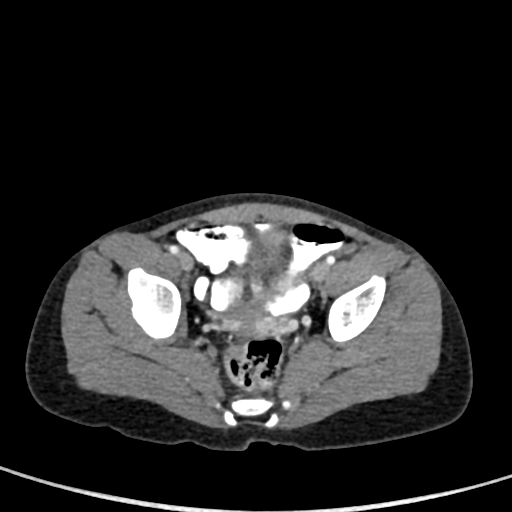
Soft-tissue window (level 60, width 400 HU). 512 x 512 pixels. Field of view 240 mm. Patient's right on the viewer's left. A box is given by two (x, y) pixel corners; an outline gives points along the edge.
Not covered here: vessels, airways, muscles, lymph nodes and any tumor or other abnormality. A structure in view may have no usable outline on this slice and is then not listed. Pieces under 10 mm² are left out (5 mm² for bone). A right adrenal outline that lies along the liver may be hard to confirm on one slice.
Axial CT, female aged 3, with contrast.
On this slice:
The large intestine is at outline (252, 220) (273, 222) (268, 229) (257, 231) (249, 245) (245, 266) (259, 276) (272, 276) (287, 267) (288, 229) (292, 224) (326, 222) (344, 232) (343, 245) (323, 254) (305, 271) (303, 279) (310, 286) (311, 294) (299, 309) (289, 315) (264, 315) (265, 302) (260, 297) (232, 303) (223, 311) (194, 297) (195, 280) (202, 275) (208, 278) (215, 276) (177, 241) (175, 231) (193, 222) (238, 224). The urinary bladder is at (225, 299)-(263, 318); (248, 226)-(287, 274). The rectum is at outline (265, 338) (273, 338) (282, 344) (279, 379) (271, 393) (248, 393) (237, 387) (229, 379) (224, 368) (222, 355) (225, 348) (231, 343). The uterus and cervix are at (222, 317)-(278, 339). Bones at outline (134, 268) (141, 268) (148, 274) (168, 280) (179, 293) (180, 313) (173, 332) (167, 337) (152, 337) (132, 314) (133, 304) (128, 293) (128, 274); (224, 411)-(235, 424); (232, 399)-(271, 414); (266, 414)-(277, 426); outline (373, 275) (382, 277) (385, 282) (383, 298) (376, 314) (357, 335) (341, 342) (336, 341) (332, 337) (328, 325) (329, 311) (332, 304) (340, 296) (368, 281). Skin surface at outline (236, 192) (285, 194) (326, 206) (402, 240) (433, 267) (457, 305) (471, 354) (471, 393) (463, 412) (454, 421) (408, 439) (349, 451) (305, 451) (262, 444) (221, 452) (186, 444) (154, 445) (107, 429) (73, 423) (47, 411) (34, 398) (26, 379) (28, 340) (42, 299) (64, 263) (87, 244) (115, 228) (187, 202).